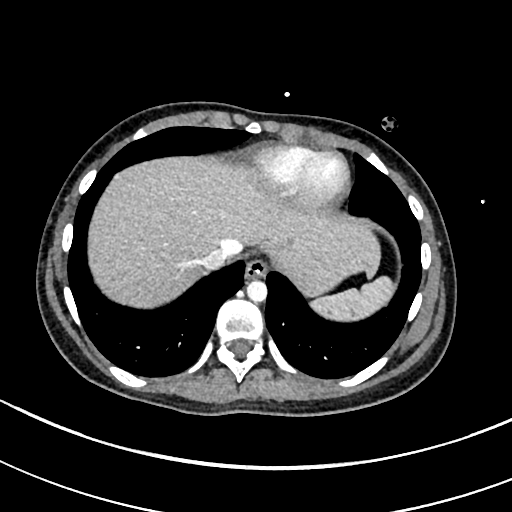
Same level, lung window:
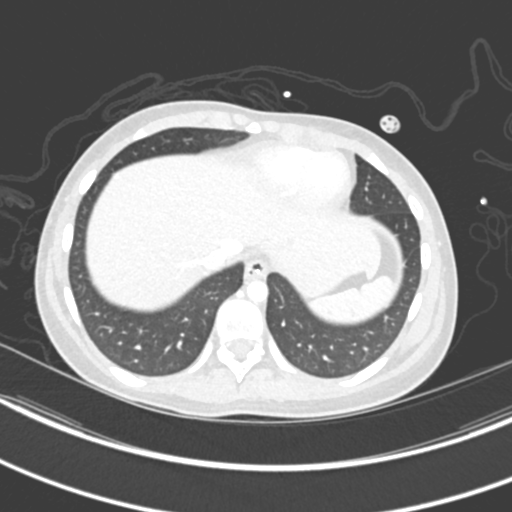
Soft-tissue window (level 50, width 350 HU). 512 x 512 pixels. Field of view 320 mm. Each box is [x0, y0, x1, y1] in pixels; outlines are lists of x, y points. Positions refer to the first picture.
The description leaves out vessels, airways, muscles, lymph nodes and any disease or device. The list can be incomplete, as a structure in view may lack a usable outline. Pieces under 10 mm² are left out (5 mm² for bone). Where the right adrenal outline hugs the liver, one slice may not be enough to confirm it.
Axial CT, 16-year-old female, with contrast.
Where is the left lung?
Outline 356,155 385,175 407,203 419,227 421,275 401,329 374,361 342,377 317,377 294,366 282,354 269,331 266,324 266,278 272,272 286,278 316,316 335,324 362,322 389,306 402,280 402,252 396,237 382,224 368,215 356,215 350,210 350,193 356,182.
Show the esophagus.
Outline 252,259 262,259 267,263 269,270 262,279 247,280 244,278 246,265.
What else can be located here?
Vertebral canal: outline 237,338 243,338 247,340 249,343 249,350 246,354 242,356 235,355 230,348 231,342
Right lung: outline 188,126 238,130 243,138 228,147 152,157 116,171 99,194 87,223 85,263 91,282 109,302 143,312 169,306 202,279 237,262 243,267 243,283 217,308 211,332 190,365 168,375 140,375 111,361 95,345 80,318 68,278 74,219 82,197 98,173 123,148 161,130
Heart: outline 265,140 338,150 349,170 350,184 346,197 331,209 306,211 278,196 240,156 245,148
Liver: outline 168,157 215,158 238,164 296,210 339,216 368,227 379,245 377,269 370,278 361,270 312,295 304,291 260,246 246,247 234,237 223,236 217,247 197,260 205,268 205,273 169,301 146,307 111,298 95,281 88,259 88,233 95,208 118,173 143,162
Spleen: outline 381,276 387,276 393,282 394,287 392,293 380,307 360,319 333,320 319,314 309,305 309,303 316,298 336,294 351,288 355,288 360,292 362,286 371,283
Bone: [62, 224, 72, 250]; outline 66,287 71,292 79,323 77,323 72,317 66,303 64,297 64,289; [79, 170, 95, 193]; outline 111,367 119,368 138,379 143,380 145,383 137,387 127,385 120,381 110,371; [134, 129, 145, 138]; outline 209,343 211,344 211,350 204,362 197,369 192,372 189,371 199,361; outline 238,299 253,304 259,310 262,329 256,339 238,337 225,341 223,344 238,362 245,361 248,352 260,341 264,352 260,355 259,360 243,375 240,381 236,379 235,374 229,367 220,360 217,353 222,345 221,336 217,329 219,311 225,303; [246, 123, 260, 133]; outline 270,341 275,345 282,358 295,371 294,372 288,371 279,366 270,350; outline 384,357 387,359 381,368 363,381 352,386 344,386 340,384 345,380 351,379 359,372; [367, 154, 387, 173]; [408, 196, 423, 219]; [408, 293, 422, 320]; [421, 243, 430, 268]
Body surface (skin): outline 196,101 221,102 264,113 308,114 341,120 380,136 417,171 433,195 447,231 455,265 457,301 453,330 445,352 433,370 414,387 377,405 332,415 285,417 239,412 197,417 117,397 85,379 62,356 46,330 36,297 40,241 62,185 88,149 129,116 161,104